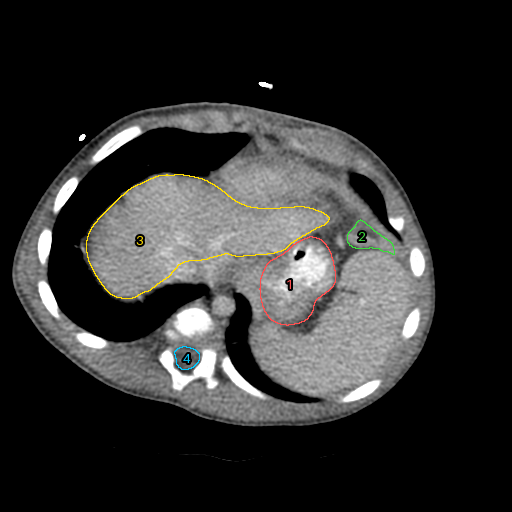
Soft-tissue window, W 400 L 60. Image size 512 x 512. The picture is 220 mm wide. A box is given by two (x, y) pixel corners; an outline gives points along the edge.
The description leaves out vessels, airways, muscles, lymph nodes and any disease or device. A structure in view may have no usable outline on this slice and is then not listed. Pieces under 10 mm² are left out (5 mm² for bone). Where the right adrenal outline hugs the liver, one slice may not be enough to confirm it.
Axial CT, male under 2 years old, with intravenous and oral contrast.
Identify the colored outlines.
1: stomach
2: small intestine
3: liver
4: spinal canal
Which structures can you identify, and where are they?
- Spinal canal: (174, 346)-(199, 369)
- Right lung: outline (158, 128) (217, 134) (218, 165) (202, 175) (162, 171) (146, 176) (121, 192) (92, 221) (77, 247) (98, 286) (119, 302) (142, 302) (155, 291) (175, 284) (204, 285) (206, 291) (181, 305) (158, 327) (141, 337) (107, 339) (78, 325) (58, 305) (48, 278) (54, 224) (79, 183) (96, 165) (126, 143)
- Left lung: outline (238, 295) (245, 298) (250, 307) (250, 320) (247, 327) (246, 342) (253, 360) (271, 381) (302, 396) (303, 399) (291, 400) (271, 395) (249, 382) (233, 364) (227, 350) (225, 334) (236, 310) (236, 296); outline (354, 174) (365, 177) (377, 188) (381, 194) (385, 207) (386, 223) (383, 223) (381, 221) (369, 204) (352, 185) (351, 176)
- Heart: outline (239, 160) (266, 162) (302, 169) (320, 178) (323, 188) (315, 195) (290, 203) (275, 205) (254, 203) (236, 194) (220, 175) (223, 166)
- Liver: outline (166, 174) (202, 178) (247, 206) (304, 206) (323, 212) (329, 219) (281, 251) (243, 256) (225, 253) (185, 261) (150, 290) (132, 298) (116, 297) (104, 288) (88, 261) (88, 233) (97, 219) (128, 189)
- Spleen: outline (361, 250) (387, 254) (401, 263) (407, 272) (409, 298) (397, 336) (381, 365) (363, 381) (329, 395) (317, 396) (298, 391) (277, 379) (262, 365) (250, 344) (249, 332) (263, 323) (298, 334) (312, 331) (340, 299) (343, 292) (340, 275) (345, 261)
- Stomach: outline (309, 236) (321, 239) (328, 247) (334, 265) (335, 282) (315, 301) (307, 319) (288, 325) (277, 323) (268, 317) (262, 306) (259, 289) (262, 272) (270, 260)
- Small intestine: outline (360, 219) (392, 243) (394, 254) (387, 251) (382, 251) (378, 248) (355, 248) (349, 245) (347, 242) (347, 234) (355, 225) (356, 222)
- Bones: (38, 230)-(51, 263); (38, 281)-(58, 317); (54, 178)-(77, 211); (77, 333)-(105, 348); outline (132, 127) (137, 127) (139, 129) (139, 133) (101, 159) (97, 161) (93, 159) (96, 153) (109, 140) (120, 132); outline (166, 350) (168, 350) (172, 355) (173, 367) (182, 375) (185, 376) (193, 375) (193, 371) (201, 361) (203, 354) (202, 353) (204, 350) (213, 351) (215, 353) (215, 361) (213, 365) (211, 378) (216, 382) (216, 384) (210, 388) (208, 387) (207, 379) (203, 376) (198, 376) (190, 380) (180, 389) (174, 388) (172, 375) (160, 360) (161, 355); (175, 308)-(211, 335); outline (226, 357) (228, 358) (237, 373) (258, 391) (262, 395) (262, 397) (254, 395) (244, 390) (230, 378) (222, 365) (223, 360); (343, 380)-(379, 401); (402, 309)-(419, 337); (410, 248)-(424, 276)
- Skin surface: outline (200, 102) (258, 108) (336, 128) (366, 146) (403, 189) (431, 257) (433, 314) (425, 340) (413, 362) (387, 391) (364, 407) (336, 419) (310, 424) (240, 425) (205, 417) (173, 403) (118, 389) (95, 377) (56, 348) (24, 308) (12, 279) (16, 249) (38, 203) (65, 166) (103, 130) (125, 116) (150, 108)